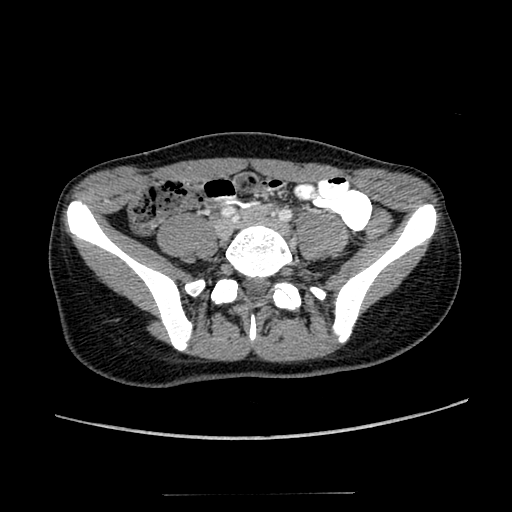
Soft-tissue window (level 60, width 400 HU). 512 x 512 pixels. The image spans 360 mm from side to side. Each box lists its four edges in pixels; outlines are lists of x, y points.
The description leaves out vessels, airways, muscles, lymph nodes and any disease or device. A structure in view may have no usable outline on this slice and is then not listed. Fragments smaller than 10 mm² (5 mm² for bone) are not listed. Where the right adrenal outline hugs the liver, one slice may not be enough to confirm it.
Transverse CT slice, 16 y, girl, IV and oral contrast given.
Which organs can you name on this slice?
Small intestine and large intestine.
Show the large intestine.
Outline (372, 201) (389, 212) (394, 218) (394, 223) (392, 227) (383, 235) (372, 240) (367, 240) (365, 236) (365, 229) (368, 220) (372, 214).
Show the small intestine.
Outline (241, 172) (256, 174) (261, 181) (284, 180) (285, 184) (273, 192) (249, 196) (251, 200) (271, 201) (286, 197) (299, 184) (345, 176) (350, 190) (367, 197) (370, 213) (358, 231) (351, 230) (333, 209) (304, 202) (280, 205) (274, 213) (256, 218) (241, 216) (230, 203) (179, 211) (152, 226) (134, 224) (128, 216) (129, 202) (150, 181) (178, 179) (196, 184) (230, 178).
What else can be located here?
Bones: outline (75, 201) (79, 201) (87, 207) (101, 230) (124, 253) (173, 281) (179, 293) (181, 308) (191, 324) (184, 349) (177, 349) (172, 344) (149, 288) (134, 270) (120, 257) (79, 238) (70, 231) (67, 210) (69, 205); outline (197, 280) (202, 280) (204, 282) (204, 286) (201, 291) (194, 296) (186, 291) (185, 286) (186, 284); outline (222, 279) (230, 279) (235, 281) (237, 284) (237, 293) (235, 298) (229, 302) (216, 303) (211, 298) (211, 294) (215, 285); outline (254, 225) (262, 225) (278, 233) (287, 244) (291, 254) (290, 262) (270, 275) (253, 277) (246, 275) (235, 268) (226, 257) (226, 250) (235, 237) (242, 230); left=249, top=316, right=256, bottom=339; outline (280, 283) (291, 284) (297, 289) (300, 298) (300, 304) (294, 309) (279, 307) (274, 301) (273, 295) (278, 288) (276, 287) (276, 285); left=310, top=287, right=325, bottom=299; outline (425, 204) (430, 204) (436, 214) (432, 234) (390, 262) (378, 273) (365, 293) (350, 334) (344, 341) (340, 341) (339, 335) (333, 327) (336, 317) (335, 303) (340, 290) (348, 280) (370, 266) (397, 241) (412, 215)
Skin surface: outline (221, 132) (265, 132) (316, 140) (377, 160) (410, 166) (429, 176) (443, 196) (461, 256) (457, 292) (449, 310) (432, 332) (412, 348) (382, 363) (311, 377) (233, 377) (166, 388) (145, 388) (112, 381) (82, 364) (64, 338) (48, 267) (52, 222) (63, 189) (78, 174) (102, 162)